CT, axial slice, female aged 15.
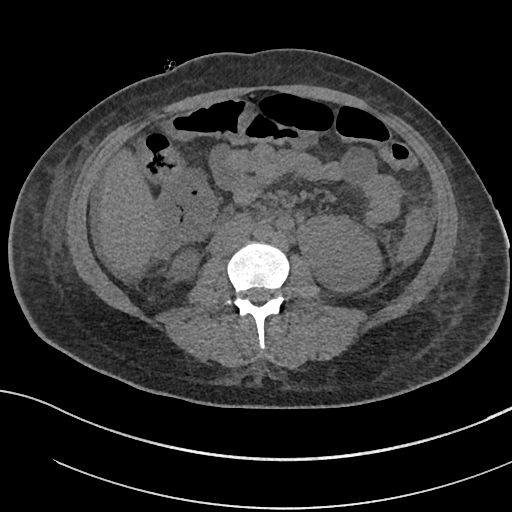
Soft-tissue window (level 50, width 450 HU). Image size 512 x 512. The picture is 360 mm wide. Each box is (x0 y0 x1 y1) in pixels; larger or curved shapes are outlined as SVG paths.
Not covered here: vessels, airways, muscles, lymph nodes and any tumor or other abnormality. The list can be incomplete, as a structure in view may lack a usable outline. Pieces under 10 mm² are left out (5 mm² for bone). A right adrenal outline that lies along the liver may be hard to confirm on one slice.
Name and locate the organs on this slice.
The liver is at outline M125 146L147 184L158 214L153 253L147 270L139 277L124 275L111 266L104 255L100 237L99 212L104 180L112 160Z; 28.2 cm². The small intestine is at outline M221 143L233 149L266 144L276 150L304 144L310 147L307 151L319 160L336 162L350 148L374 149L379 158L377 170L403 183L405 194L400 215L393 221L368 228L362 219L369 202L354 187L341 180H307L289 172L266 185L250 204L239 205L231 193L217 186L210 170V152Z; outline M278 92L308 97L330 105L334 111L332 127L324 132L302 129L279 123L261 112L255 104L256 101L267 94Z; 50.6 cm². Large intestine at outline M226 98L247 100L281 126L318 132L319 140L314 144L254 143L238 146L210 136L173 140V146L198 165L208 178L218 200L219 213L207 238L182 246L165 263H156L154 256L160 232V213L134 155L136 144L151 125Z; outline M343 104L365 110L384 121L393 136L407 145L416 155L418 163L415 169L403 168L396 170L392 168L381 156L378 149L370 143L342 142L335 131L334 124L336 110L338 106Z; outline M409 190H413L419 202L428 208L429 221L425 244L421 252L410 264L405 266L398 260V249L405 234L404 230L409 202Z; 75.8 cm². Right kidney: outline M186 250H197L199 252V268L197 274L193 279L186 283H170L168 279V266L173 258Z; 4.4 cm². The left kidney is at outline M320 213L336 214L353 220L377 243L382 257V270L378 279L367 289L358 293L334 291L325 287L311 271L300 250L297 233L307 219Z; 25.5 cm². Bones: (226 300 230 303); outline M249 244H265L276 248L284 255L288 263V270L285 279L279 287L269 288L263 285H254L244 290H236L228 274V264L237 252Z; outline M278 297H281L283 299L279 305L277 313H270L264 318V346L261 347L258 335V328L254 317L250 313L241 315L240 309L235 303V301L238 298L243 300L246 299L252 305L260 307L268 301Z. The skin surface is at outline M276 48H301L331 54L384 76L422 104L459 145L489 193L510 238V300L485 346L450 375L394 397L346 407L246 409L212 407L147 393L89 369L47 343L28 322L16 298L8 266V235L14 207L25 180L40 157L91 108L139 80L170 72L207 54L250 53Z.